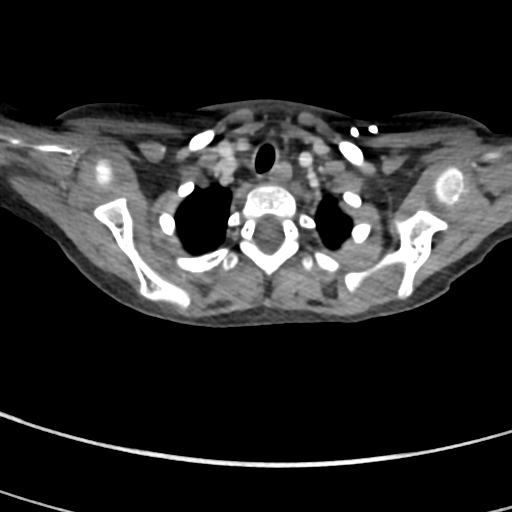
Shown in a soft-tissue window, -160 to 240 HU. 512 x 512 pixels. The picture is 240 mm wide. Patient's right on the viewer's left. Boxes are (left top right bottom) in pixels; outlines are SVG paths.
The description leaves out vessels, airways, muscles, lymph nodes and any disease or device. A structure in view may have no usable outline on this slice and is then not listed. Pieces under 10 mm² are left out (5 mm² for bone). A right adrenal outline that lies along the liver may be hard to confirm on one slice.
Pediatric CT, axial slice, female, 4 years old, contrast given.
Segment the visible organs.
| Structure | Location |
|---|---|
| Spinal canal | (253 218 283 254) |
| Right lung | outline M214 186L228 190L231 195L227 209L225 232L221 242L212 249L194 253L182 240L176 224V213L183 202L196 189L206 190Z |
| Left lung | (316 198 351 247) |
| Esophagus | (271 161 291 180) |
| Bones | outline M120 198L125 199V206L131 219L132 244L138 256L158 277L182 290L189 300L187 305L184 306L169 299H153L141 292V282L133 262L118 245L110 228L98 219L94 213L98 207Z; (97 164 109 181); (159 213 174 234); (178 182 193 196); outline M221 249H224L236 256V263L231 267L229 266L226 268L224 266V260L222 259L217 264L208 269L199 272H194L184 269L178 263V259L180 258H196L211 254Z; (189 130 213 150); (228 213 238 225); outline M285 220H290L297 230V236L294 240L297 243V249L274 270L268 273L247 255L242 250L240 245L242 242L247 241L254 245L263 254L268 256L273 255L283 245L285 241V234L283 229V222Z; outline M262 187H275L284 190L293 198L295 208L291 215L280 216L274 213L266 212L259 216L251 217L250 218L254 222V229L250 239H246L242 235L241 231L245 223L250 218L243 211L248 200V195Z; (300 216 314 227); (316 253 337 271); (339 142 362 165); (343 191 360 207); (345 272 367 290); (352 223 369 243); outline M421 210L428 212L444 222L446 227L436 230L431 235L430 253L416 270L411 284V291L407 295H400L399 290L406 269L405 263L403 261H394L379 267L377 266L389 254L395 253L401 246V235L398 229V223L404 222Z; (436 169 461 203) |
| Skin surface | outline M248 99L301 102L363 118L412 111L451 112L490 128L510 132V240L497 246L435 299L400 313L346 323L205 327L153 317L120 303L86 278L45 234L1 210V102L31 115L48 118L78 106L100 102H127L183 110Z |